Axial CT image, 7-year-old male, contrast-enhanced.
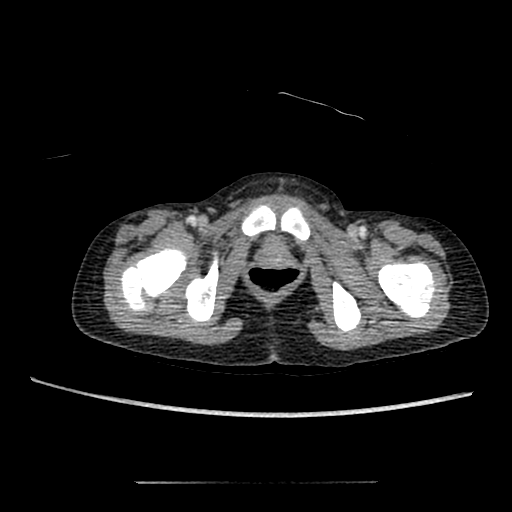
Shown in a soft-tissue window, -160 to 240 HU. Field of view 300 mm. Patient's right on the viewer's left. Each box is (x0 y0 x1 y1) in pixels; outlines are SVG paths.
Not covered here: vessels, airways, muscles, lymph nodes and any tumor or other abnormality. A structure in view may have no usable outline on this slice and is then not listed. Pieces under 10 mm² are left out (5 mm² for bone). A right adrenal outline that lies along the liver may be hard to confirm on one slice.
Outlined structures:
[{"structure": "bladder", "location": ["(253 232 295 261)"], "area": "area 2.9 cm²"},
{"structure": "rectum", "location": ["(242 263 305 306)"], "area": "area 7.0 cm²"},
{"structure": "upper right femur", "location": ["outline M173 247L180 249L186 255L185 269L182 274L161 293L154 296L146 293L144 295V305L141 309L133 308L126 300L123 292V272L127 268L135 266L144 258Z"], "area": "area 8.4 cm²"},
{"structure": "upper left femur", "location": ["(378 264 434 316)"], "area": "area 7.8 cm²"},
{"structure": "remaining bones", "location": ["(185 260 218 321)", "(242 206 275 235)", "(281 208 309 240)", "(332 282 360 331)"]},
{"structure": "body surface (skin)", "location": ["outline M262 172L290 173L314 180L355 210L420 216L447 227L464 244L483 280L488 302L483 328L468 339L438 349L346 367H223L129 351L93 339L78 327L72 314L74 283L90 244L107 225L149 206L201 200L240 178Z"]}]